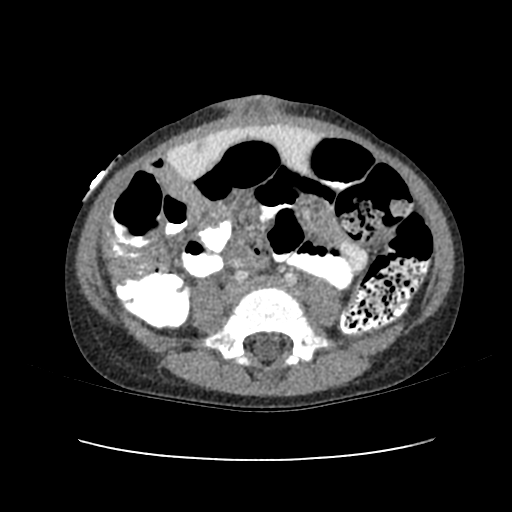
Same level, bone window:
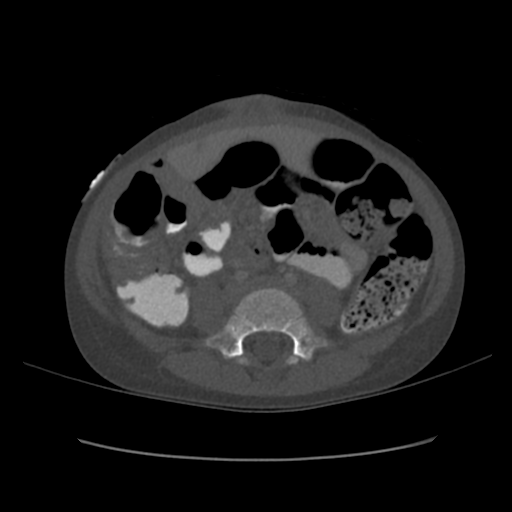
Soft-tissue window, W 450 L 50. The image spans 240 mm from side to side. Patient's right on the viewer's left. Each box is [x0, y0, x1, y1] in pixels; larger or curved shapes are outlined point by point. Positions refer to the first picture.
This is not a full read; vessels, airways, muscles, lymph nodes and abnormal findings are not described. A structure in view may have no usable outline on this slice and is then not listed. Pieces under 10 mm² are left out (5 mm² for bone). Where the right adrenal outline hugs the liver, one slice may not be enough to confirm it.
Axial CT image, 3-year-old boy, contrast-enhanced.
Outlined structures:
Small intestine: outline 266,123 298,124 346,136 370,148 377,158 360,179 340,186 331,202 336,226 367,253 363,268 342,291 307,271 275,262 266,238 259,232 233,236 223,251 225,268 209,277 186,278 174,265 163,222 166,188 155,171 142,164 204,134; about 56.7 cm² on this slice
Large intestine: outline 136,168 150,170 163,187 163,234 173,268 189,290 188,318 182,326 174,329 155,329 124,310 102,255 100,240 106,208; [225, 234, 272, 271]; outline 378,160 395,166 415,193 433,230 433,256 421,286 398,319 366,335 348,338 339,329 340,314 370,255 339,227 334,217 333,202 341,188 362,180; about 49.4 cm² on this slice
Skeleton: outline 264,289 280,290 295,300 313,335 325,340 327,344 316,347 308,360 299,358 296,363 291,364 286,360 292,354 293,340 280,331 263,330 247,335 242,342 244,352 242,355 247,363 240,363 235,357 226,358 217,347 206,345 208,338 223,330 245,296
Outer skin contour: outline 252,95 314,104 349,118 411,161 435,186 453,216 464,265 455,321 442,347 421,370 383,392 290,411 245,411 192,405 137,395 120,388 90,365 76,342 66,303 65,260 74,222 92,182 112,161 156,130 211,104